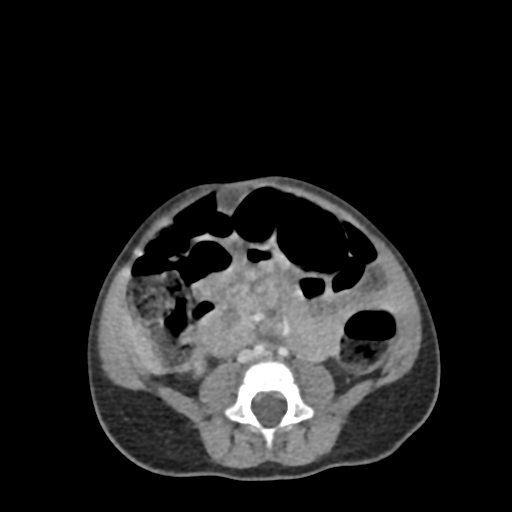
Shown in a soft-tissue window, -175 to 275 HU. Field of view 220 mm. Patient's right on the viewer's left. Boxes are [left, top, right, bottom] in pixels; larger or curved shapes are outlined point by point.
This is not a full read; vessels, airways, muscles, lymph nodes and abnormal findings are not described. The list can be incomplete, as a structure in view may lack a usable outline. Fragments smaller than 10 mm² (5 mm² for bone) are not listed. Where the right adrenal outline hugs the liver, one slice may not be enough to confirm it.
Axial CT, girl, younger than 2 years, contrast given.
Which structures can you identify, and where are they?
The liver is at outline 126,310 161,364 163,369 163,372 161,374 154,375 150,373 143,366 137,357 128,334 126,323. The small bowel is at outline 219,186 247,187 231,210 235,235 246,244 274,246 290,266 305,274 331,276 338,272 351,253 341,218 356,224 371,238 380,253 393,288 396,310 365,306 351,311 339,328 332,355 321,361 302,359 284,345 267,343 247,346 221,362 201,357 190,337 194,319 192,294 178,267 190,245 164,224 187,202. Large bowel at outline 162,226 189,247 177,261 177,269 191,299 192,318 188,336 195,359 178,376 166,371 132,315 125,297 132,264 147,240; outline 260,185 276,186 332,212 343,226 349,245 343,265 331,274 301,271 275,245 253,244 240,238 232,218 233,209 249,190; outline 365,308 389,310 397,320 397,333 393,348 384,362 369,373 356,374 338,362 336,343 346,319 355,311. Right kidney: [193, 361, 205, 377]. Bone at outline 264,362 276,362 284,365 291,373 301,401 312,410 310,417 281,426 280,424 288,408 285,396 277,390 258,391 251,399 250,409 263,429 273,429 269,444 260,428 232,419 226,414 226,411 237,401 238,392 244,383 246,372 252,366. Body surface (skin) at outline 271,177 309,184 336,196 372,223 405,259 425,297 437,335 441,368 435,402 425,420 400,447 378,461 363,465 337,467 303,477 273,481 212,476 174,477 145,469 131,461 110,440 100,424 90,393 86,344 90,319 102,284 138,229 172,198 205,184.